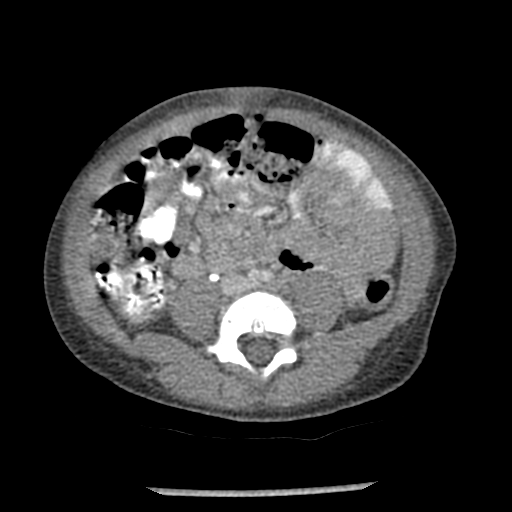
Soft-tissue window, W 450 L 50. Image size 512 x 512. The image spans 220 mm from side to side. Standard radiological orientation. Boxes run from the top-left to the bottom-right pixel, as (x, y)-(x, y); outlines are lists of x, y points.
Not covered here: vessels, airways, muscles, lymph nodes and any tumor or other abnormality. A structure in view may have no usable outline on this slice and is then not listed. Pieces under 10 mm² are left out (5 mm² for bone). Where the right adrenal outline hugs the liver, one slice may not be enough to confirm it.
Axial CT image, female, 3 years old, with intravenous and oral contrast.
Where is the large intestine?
Outline (134, 157) (147, 163) (149, 185) (133, 237) (157, 249) (165, 266) (168, 286) (164, 313) (150, 325) (137, 329) (123, 326) (98, 290) (90, 261) (89, 221) (94, 198) (117, 169); outline (234, 110) (269, 114) (315, 134) (316, 148) (310, 164) (284, 193) (273, 195) (253, 187) (246, 179) (230, 178) (226, 174) (226, 163) (218, 155) (204, 151) (191, 141) (189, 129) (193, 124); (360, 272)-(395, 312); about 32.4 cm² on this slice.
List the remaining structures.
- Small intestine: outline (177, 132) (186, 134) (196, 149) (219, 158) (229, 180) (244, 181) (253, 190) (274, 197) (289, 192) (308, 172) (321, 136) (334, 138) (354, 149) (374, 169) (391, 200) (399, 234) (393, 266) (373, 269) (363, 275) (355, 308) (346, 305) (339, 284) (330, 274) (323, 271) (290, 273) (264, 260) (241, 261) (228, 270) (187, 277) (172, 293) (168, 268) (158, 246) (135, 235) (151, 186) (150, 165) (136, 151) (158, 138); about 50.9 cm² on this slice
- Skeleton: outline (258, 291) (278, 297) (290, 309) (295, 319) (294, 328) (289, 335) (264, 330) (255, 335) (244, 332) (237, 337) (237, 348) (253, 370) (230, 361) (220, 361) (218, 356) (208, 348) (213, 346) (220, 337) (224, 314) (237, 299); (263, 348)-(296, 377)
- Outer skin contour: outline (234, 86) (263, 86) (300, 92) (359, 118) (395, 144) (420, 169) (448, 212) (455, 236) (455, 258) (425, 354) (405, 382) (380, 397) (341, 411) (296, 421) (249, 423) (221, 419) (164, 405) (111, 383) (71, 352) (54, 325) (43, 280) (46, 243) (61, 200) (82, 163) (112, 133) (152, 106) (187, 92)